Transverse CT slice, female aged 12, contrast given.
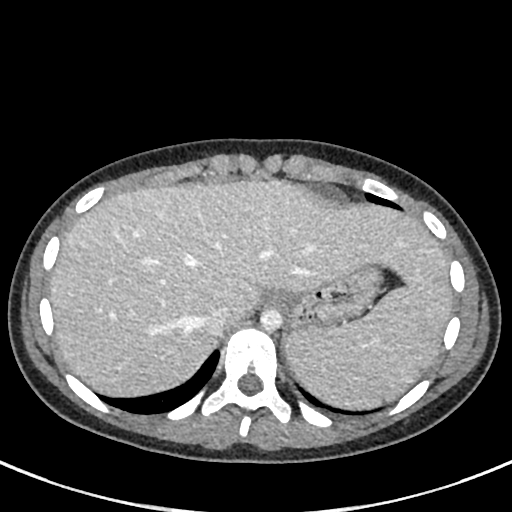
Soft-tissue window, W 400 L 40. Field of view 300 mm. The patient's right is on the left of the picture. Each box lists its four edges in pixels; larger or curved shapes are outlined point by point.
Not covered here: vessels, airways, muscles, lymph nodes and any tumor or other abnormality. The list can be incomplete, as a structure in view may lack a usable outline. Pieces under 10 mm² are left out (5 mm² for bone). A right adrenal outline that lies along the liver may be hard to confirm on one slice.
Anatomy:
Spinal canal: outline (244, 376) (253, 376) (257, 378) (261, 382) (262, 388) (253, 394) (246, 394) (238, 386) (239, 381)
Right lung: outline (215, 352) (218, 354) (217, 363) (207, 381) (193, 396) (172, 409) (157, 413) (136, 413) (117, 407) (111, 404) (108, 400) (140, 398) (172, 390) (189, 380)
Left lung: left=369, top=195, right=388, bottom=204
Heart: outline (316, 182) (324, 182) (337, 186) (347, 193) (350, 198) (345, 201) (339, 201) (322, 195) (313, 190) (308, 185) (309, 183)
Esophagus: outline (271, 289) (284, 290) (292, 296) (292, 302) (284, 311) (267, 307) (262, 303) (262, 295) (266, 291)
Liver: outline (276, 179) (292, 182) (339, 204) (363, 202) (397, 210) (427, 227) (442, 249) (448, 275) (449, 311) (441, 336) (437, 335) (408, 285) (389, 267) (372, 263) (302, 293) (280, 287) (264, 289) (259, 301) (220, 337) (199, 367) (185, 380) (167, 389) (138, 396) (110, 396) (92, 389) (69, 371) (54, 330) (51, 284) (60, 244) (79, 219) (103, 200) (129, 192) (187, 182) (219, 184)
Spleen: outline (401, 287) (409, 289) (439, 342) (429, 367) (403, 395) (370, 409) (341, 408) (320, 400) (291, 375) (280, 352) (286, 334) (307, 328) (338, 326) (362, 318) (386, 293)
Stomach: outline (369, 267) (381, 269) (384, 272) (384, 282) (379, 295) (364, 312) (355, 317) (324, 325) (307, 326) (296, 330) (290, 330) (286, 326) (286, 314) (301, 296)
Bones: outline (44, 298) (49, 302) (52, 313) (53, 326) (49, 334) (46, 333) (43, 328) (40, 317) (40, 302); outline (53, 237) (56, 237) (58, 239) (59, 245) (52, 266) (46, 269) (43, 264) (43, 255) (48, 242); outline (67, 375) (74, 377) (90, 390) (105, 406) (107, 411) (105, 412) (99, 410) (82, 399) (68, 384) (66, 379); outline (97, 188) (103, 188) (102, 194) (99, 199) (85, 211) (78, 212) (76, 210) (76, 204) (78, 201) (88, 192); outline (201, 392) (202, 394) (199, 399) (199, 402) (189, 415) (179, 419) (172, 419) (168, 416) (169, 413) (185, 404); outline (246, 329) (264, 333) (273, 344) (276, 360) (273, 380) (279, 397) (289, 407) (289, 418) (286, 422) (282, 422) (264, 405) (252, 409) (229, 402) (206, 416) (202, 413) (206, 400) (220, 388) (227, 376) (225, 356) (230, 338) with a hole (252, 370) (261, 378) (264, 388) (248, 397) (238, 389) (237, 380) (242, 374); left=240, top=416, right=250, bottom=436; outline (301, 402) (325, 416) (331, 423) (328, 426) (317, 426) (307, 421) (300, 407); outline (367, 179) (374, 180) (383, 184) (393, 191) (396, 195) (396, 198) (389, 199) (363, 189) (364, 182); outline (423, 381) (427, 381) (428, 385) (423, 394) (417, 400) (401, 411) (390, 413) (399, 403) (399, 401) (409, 391); outline (425, 212) (431, 213) (439, 220) (445, 229) (445, 237) (438, 237) (427, 226) (424, 221); outline (454, 317) (456, 317) (459, 320) (459, 329) (453, 345) (448, 349) (445, 346) (444, 334) (447, 325); outline (454, 261) (459, 263) (463, 271) (464, 285) (460, 291) (456, 290) (451, 283) (450, 267) (451, 263)
Skin surface: outline (215, 138) (296, 138) (352, 148) (415, 175) (457, 212) (477, 241) (493, 274) (501, 307) (501, 329) (497, 349) (486, 374) (452, 413) (419, 435) (360, 455) (304, 463) (224, 463) (153, 453) (100, 437) (60, 417) (34, 392) (12, 351) (7, 310) (16, 263) (36, 223) (68, 188) (111, 162) (154, 148)